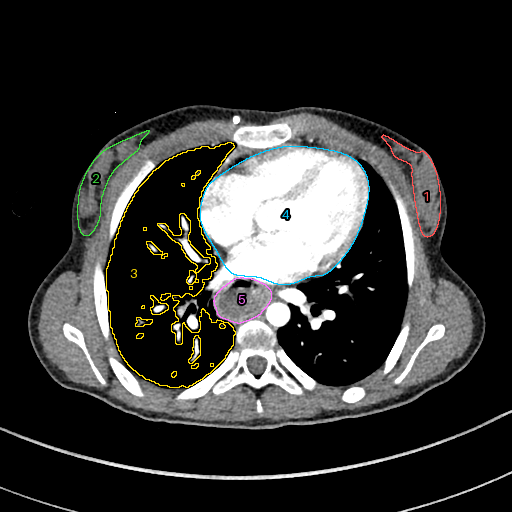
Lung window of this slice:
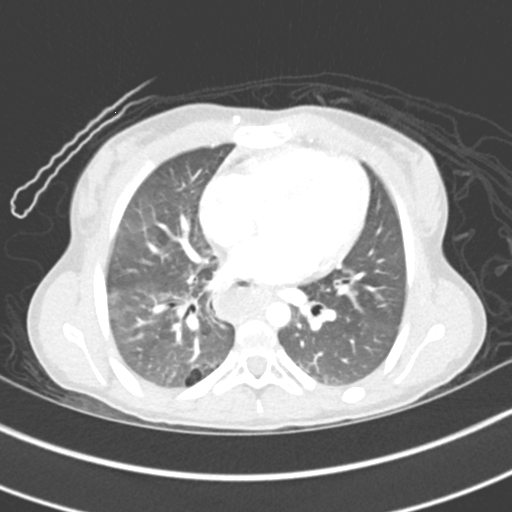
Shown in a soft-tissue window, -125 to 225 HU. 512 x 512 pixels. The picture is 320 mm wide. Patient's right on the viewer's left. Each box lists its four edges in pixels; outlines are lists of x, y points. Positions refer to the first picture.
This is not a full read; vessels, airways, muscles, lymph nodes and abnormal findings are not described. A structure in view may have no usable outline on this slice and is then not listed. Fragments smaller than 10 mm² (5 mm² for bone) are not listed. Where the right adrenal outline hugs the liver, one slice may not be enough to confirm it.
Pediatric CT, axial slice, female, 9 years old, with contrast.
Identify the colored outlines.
1: left breast
2: right breast
3: right lung
4: heart
5: esophagus
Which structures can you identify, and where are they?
- Spinal canal: left=247, top=356, right=266, bottom=374
- Right lung: outline (227, 142) (233, 143) (234, 147) (203, 188) (197, 209) (201, 233) (210, 246) (206, 252) (215, 257) (217, 266) (210, 278) (202, 280) (203, 287) (196, 295) (172, 296) (179, 301) (173, 308) (178, 321) (171, 325) (171, 330) (175, 333) (175, 342) (180, 344) (182, 323) (192, 332) (197, 332) (203, 308) (212, 322) (217, 319) (233, 327) (233, 345) (210, 373) (192, 385) (159, 385) (145, 379) (127, 364) (110, 327) (106, 268) (114, 239) (134, 193) (153, 170) (165, 160) (187, 150) (201, 146) (213, 148) with a hole (181, 213) (190, 221) (190, 244) (203, 257) (210, 259) (197, 272) (197, 265) (185, 255) (181, 245) (157, 224) (164, 223) (173, 235) (180, 235) with a hole (147, 241) (150, 241) (162, 253) (154, 254) (147, 246) with a hole (190, 270) (196, 274) (191, 284) (186, 281) with a hole (151, 295) (160, 303) (165, 303) (168, 308) (159, 314) (153, 314) (150, 309) (153, 306) with a hole (137, 317) (152, 321) (149, 324) (136, 326) with a hole (196, 335) (200, 339) (200, 354) (190, 363) (188, 360) (193, 353)
- Left lung: outline (366, 167) (385, 186) (399, 219) (405, 256) (405, 304) (395, 340) (385, 358) (360, 379) (338, 385) (326, 379) (319, 381) (301, 364) (297, 365) (280, 344) (278, 331) (292, 320) (294, 308) (314, 332) (325, 322) (336, 318) (336, 312) (325, 305) (318, 313) (313, 313) (312, 307) (319, 302) (310, 301) (299, 287) (322, 278) (334, 269) (338, 270) (358, 239) (370, 200) with a hole (360, 271) (364, 274) (351, 286) (356, 292) (356, 308) (347, 295) (337, 294) (333, 281) (341, 279) (346, 282) (352, 273)
- Heart: outline (282, 146) (316, 147) (346, 154) (361, 165) (369, 186) (361, 225) (341, 260) (323, 275) (290, 284) (231, 273) (200, 221) (202, 197) (211, 181) (250, 156)
- Esophagus: left=213, top=277, right=271, bottom=323
- Right breast: outline (146, 130) (149, 131) (141, 140) (137, 151) (120, 164) (109, 177) (101, 197) (100, 216) (97, 225) (89, 235) (83, 235) (78, 227) (77, 204) (80, 185) (89, 166) (106, 148)
- Left breast: outline (383, 134) (411, 150) (416, 152) (424, 151) (433, 163) (440, 191) (440, 213) (437, 227) (430, 236) (427, 237) (422, 234) (418, 223) (411, 166) (393, 155) (390, 147) (381, 137)
- Skeleton: outline (65, 324) (69, 324) (81, 332) (89, 358) (103, 378) (104, 383) (102, 383) (97, 378) (92, 369) (90, 361) (82, 348) (75, 342) (69, 340) (64, 335) (63, 327); left=94, top=268, right=108, bottom=337; outline (148, 162) (152, 163) (153, 166) (133, 190) (123, 208) (116, 227) (111, 234) (110, 224) (112, 220) (112, 214) (118, 199); outline (111, 358) (121, 364) (133, 376) (139, 386) (142, 395) (138, 396) (133, 394) (121, 383) (110, 363); outline (260, 348) (264, 351) (272, 350) (275, 354) (282, 350) (297, 367) (313, 380) (313, 387) (306, 388) (281, 362) (277, 355) (275, 360) (278, 366) (300, 388) (301, 393) (291, 393) (273, 382) (255, 387) (244, 381) (223, 392) (214, 393) (215, 386) (224, 381) (235, 369) (238, 364) (236, 360) (203, 395) (184, 399) (178, 397) (216, 370) (230, 353) (237, 352) (239, 355) (244, 349) (257, 350) with a hole (254, 354) (267, 359) (266, 370) (258, 380) (246, 367) (246, 358); left=234, top=124, right=291, bottom=147; outline (253, 320) (257, 320) (264, 323) (272, 332) (268, 334) (263, 329) (260, 328) (259, 330) (256, 330) (255, 333) (246, 333) (241, 338) (241, 341) (238, 341) (237, 334) (239, 328) (245, 323); left=342, top=387, right=364, bottom=402; outline (406, 326) (408, 328) (408, 332) (404, 346) (393, 367) (385, 373) (384, 370) (386, 360) (398, 336); outline (438, 324) (441, 324) (444, 327) (443, 335) (438, 339) (429, 341) (420, 349) (409, 371) (397, 383) (395, 380) (406, 368) (411, 357) (425, 339) (430, 328); outline (397, 199) (401, 202) (405, 214) (407, 216) (413, 242) (414, 273) (410, 284) (408, 279) (408, 265) (404, 241) (404, 232)
- Outer skin contour: outline (203, 104) (257, 110) (305, 106) (340, 110) (390, 128) (428, 154) (445, 194) (443, 255) (472, 290) (484, 315) (481, 343) (457, 374) (418, 399) (375, 415) (317, 425) (234, 429) (145, 421) (69, 389) (47, 372) (32, 346) (28, 315) (37, 289) (70, 242) (72, 204) (81, 177) (103, 146) (124, 130) (170, 110)